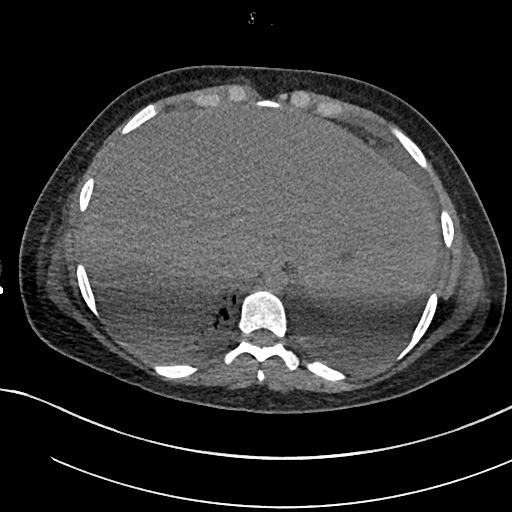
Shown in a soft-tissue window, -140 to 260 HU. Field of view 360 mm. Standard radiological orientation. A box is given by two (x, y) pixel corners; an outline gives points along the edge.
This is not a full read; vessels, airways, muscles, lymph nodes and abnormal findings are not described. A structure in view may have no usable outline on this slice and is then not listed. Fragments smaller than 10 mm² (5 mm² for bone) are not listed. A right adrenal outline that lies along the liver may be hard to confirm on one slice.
Axial CT, female aged 15.
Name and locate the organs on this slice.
Liver at outline (214, 107) (270, 108) (319, 118) (353, 135) (404, 174) (425, 197) (435, 224) (436, 263) (424, 293) (417, 298) (426, 276) (427, 253) (417, 239) (407, 235) (384, 235) (342, 259) (306, 256) (292, 261) (284, 251) (276, 250) (228, 289) (196, 330) (181, 356) (168, 363) (153, 364) (128, 352) (116, 339) (100, 311) (80, 250) (80, 237) (96, 181) (114, 153) (144, 124) (170, 114); area 269.0 cm². Vertebral canal: (248, 329)-(276, 347). The esophagus is at (271, 252)-(286, 266). Spleen: outline (393, 236) (414, 241) (425, 257) (421, 286) (407, 303) (378, 314) (339, 316) (320, 309) (304, 293) (298, 276) (298, 265) (302, 261) (343, 261) (375, 242); area 36.3 cm². Bone at outline (80, 265) (83, 267) (85, 271) (93, 295) (96, 312) (94, 312) (90, 308) (82, 295) (77, 277) (77, 270); outline (90, 179) (93, 181) (92, 191) (86, 207) (82, 210) (80, 208) (79, 201) (80, 192) (85, 183); outline (148, 106) (153, 106) (155, 113) (133, 129) (124, 133) (123, 129) (128, 122); (156, 365)-(195, 377); (194, 93)-(219, 105); outline (242, 342) (246, 342) (260, 348) (271, 347) (279, 343) (286, 351) (290, 352) (296, 358) (297, 364) (295, 368) (291, 369) (286, 364) (284, 359) (277, 354) (270, 355) (264, 360) (259, 361) (253, 354) (248, 351) (243, 351) (237, 354) (227, 363) (225, 360) (227, 354) (234, 350); (229, 86)-(243, 101); (240, 292)-(285, 336); (258, 101)-(278, 106); (258, 370)-(264, 380); (280, 94)-(285, 99); (292, 92)-(309, 106); outline (315, 362) (319, 362) (332, 370) (339, 372) (343, 377) (337, 380) (328, 380) (314, 373) (309, 369) (308, 365); (318, 102)-(339, 115); outline (395, 131) (401, 133) (418, 148) (425, 160) (425, 166) (422, 166) (416, 161) (400, 141); outline (433, 294) (435, 294) (436, 297) (436, 306) (428, 326) (413, 346) (400, 357) (399, 356) (401, 353) (412, 340) (415, 329) (422, 317) (428, 300); (441, 212)-(453, 246). The body surface (skin) is at outline (205, 64) (291, 68) (347, 76) (390, 92) (431, 124) (467, 173) (491, 223) (507, 273) (507, 295) (501, 323) (493, 340) (480, 355) (464, 367) (394, 399) (336, 411) (276, 415) (218, 409) (151, 393) (59, 353) (36, 334) (22, 303) (18, 256) (30, 213) (56, 167) (90, 123) (123, 92) (151, 76).